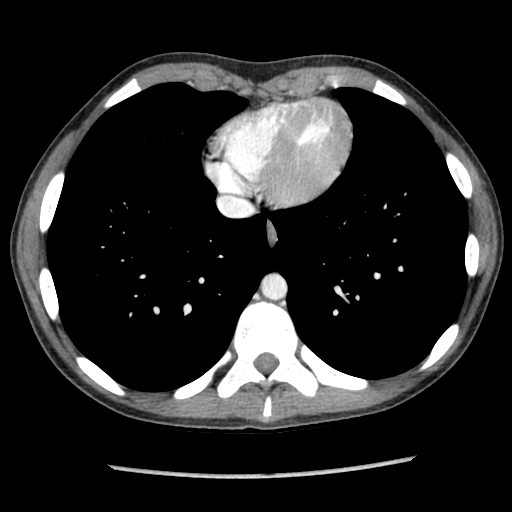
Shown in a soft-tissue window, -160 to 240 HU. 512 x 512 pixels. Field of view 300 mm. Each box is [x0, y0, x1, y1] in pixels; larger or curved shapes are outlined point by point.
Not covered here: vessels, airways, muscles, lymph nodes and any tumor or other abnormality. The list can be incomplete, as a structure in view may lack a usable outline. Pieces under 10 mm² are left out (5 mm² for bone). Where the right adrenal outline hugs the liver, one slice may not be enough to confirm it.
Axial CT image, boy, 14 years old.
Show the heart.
Outline 317,95 341,104 352,130 347,160 321,194 299,205 272,208 243,195 216,190 204,174 203,155 208,141 220,126 255,108.
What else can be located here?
Right lung: outline 176,82 198,92 230,92 246,100 240,111 207,136 199,154 199,164 202,175 215,189 213,201 221,215 232,220 257,214 265,218 265,240 272,253 268,259 270,271 259,280 240,312 221,356 187,383 171,389 145,391 117,381 87,357 68,334 60,315 58,294 48,262 48,232 68,166 96,121 113,106 136,94 158,84 with a hole 186,301 191,303 192,311 184,316 181,305 with a hole 154,305 160,307 157,316 151,310
Spinal canal: outline 266,352 274,354 278,358 279,363 273,371 267,375 264,375 256,369 253,362 258,355
Esophagus: [265, 219, 274, 234]
Left lung: outline 339,88 364,90 410,112 439,149 465,204 465,291 459,310 423,358 408,369 386,377 352,375 333,367 316,354 296,330 288,308 288,282 273,266 272,250 278,241 278,232 272,214 304,206 324,195 342,175 352,153 354,123 336,95 with a hole 374,271 382,273 380,280 371,276 with a hole 342,278 342,288 350,293 352,303 349,305 331,288
Bones: outline 59,174 63,176 59,197 49,225 44,230 42,230 40,228 39,218 43,196 50,182; outline 43,270 47,270 49,272 57,298 57,311 53,318 49,315 44,305 39,287 39,277; outline 79,358 84,358 97,366 117,385 123,393 114,393 93,380 79,366; outline 133,79 136,81 139,87 138,91 111,105 106,105 107,101 117,91; outline 228,352 230,356 226,361 220,363 214,369 209,381 203,389 186,398 176,397 175,393 181,387 198,379 214,367; outline 260,302 271,303 287,314 297,339 293,355 314,377 315,373 302,358 302,346 331,368 364,380 365,386 350,390 327,385 317,379 315,393 305,395 286,381 269,378 279,365 279,360 274,354 264,351 253,360 253,366 264,378 246,382 231,395 221,397 218,386 238,359 234,339 240,317 250,305; [263, 398, 271, 416]; outline 377,81 380,81 383,84 395,90 404,99 404,102 399,103 374,92 374,88; outline 454,325 457,326 458,330 455,339 451,345 436,361 424,368 423,365 431,355 432,350 437,341 451,326; outline 449,154 456,158 468,173 471,182 471,193 469,196 466,196 462,193 450,172 447,163 447,157; outline 471,235 476,239 478,244 478,264 477,269 473,274 470,274 467,271 465,263 466,243
Skin surface: outline 168,52 202,52 251,61 316,54 364,58 407,80 458,130 479,159 495,191 503,226 503,253 493,291 475,335 453,366 430,386 386,411 341,421 273,430 189,429 120,415 82,392 49,359 32,329 12,270 10,236 20,196 32,170 55,136 108,81 144,58